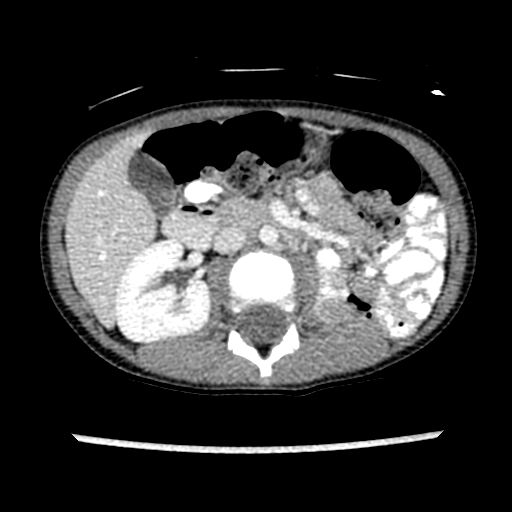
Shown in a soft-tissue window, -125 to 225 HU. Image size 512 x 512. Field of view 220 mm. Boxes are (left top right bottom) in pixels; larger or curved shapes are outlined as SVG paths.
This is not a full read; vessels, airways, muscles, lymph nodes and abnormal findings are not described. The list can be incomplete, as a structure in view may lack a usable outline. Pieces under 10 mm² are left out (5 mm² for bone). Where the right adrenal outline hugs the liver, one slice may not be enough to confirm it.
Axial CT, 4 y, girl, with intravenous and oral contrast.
On this slice:
The spinal canal is at (242 305 284 344). Liver at outline M152 128L133 151L127 165V176L131 185L145 196L153 212L157 232L125 265L114 294L115 322L108 327L88 305L72 278L64 240L65 218L76 186L96 159L119 140Z. The gallbladder is at outline M137 152H141L152 158L171 178L176 193L175 206L172 212L165 217H159L155 213L147 196L130 177V161Z. The stomach is at (308 137 327 160). The duodenum is at outline M234 198L261 202L267 207L274 220L287 228L302 232L306 237L304 244L301 247H295L277 227L271 224H266L254 231L236 225L222 226L215 232L210 246L201 250L192 249L181 240L166 236L162 232L164 221L181 205H208Z. The small intestine is at (183 181 222 204); outline M320 172H327L345 191L359 219L388 239H397L403 234L406 213L416 196L423 191L439 198L446 221L445 276L428 315L407 339L393 341L376 304L355 290L344 296L347 322L342 328L327 330L316 323V288L308 259L310 232L292 200V188Z. Large intestine: outline M255 109L285 112L305 124L306 166L295 180L280 189L246 195L216 181L177 184L165 167L142 149L148 136L163 128Z; outline M352 129L375 130L393 138L421 163L439 187L440 195L422 189L412 198L405 210L401 233L396 237H387L356 213L348 192L330 169L332 142Z; (344 293 375 318). Right kidney: outline M160 239L180 242L185 255L196 264L208 288L209 319L195 331L153 343L131 340L117 321L119 285L134 255Z. Bones: outline M291 325L295 327V330L297 332L298 347L291 353L284 354L274 361L270 365L271 373L269 375L262 376L260 369L256 364L243 356L235 354L231 349L228 348L230 333L234 331L248 346L252 347L256 351L261 359L265 360L270 356L272 349L282 341L283 337Z; outline M249 253H270L287 261L293 275V283L291 292L284 299L293 304L291 310H286L279 299L265 301L260 298L245 302V299L232 294L233 291L229 279L232 268L241 257Z. Skin surface at outline M208 100L258 103L307 100L334 104L408 124L445 150L469 191L475 215L477 247L467 294L454 317L433 340L406 359L370 375L288 393L254 394L188 389L137 377L103 360L79 338L52 301L41 266L42 211L58 170L79 144L104 128L162 108Z.